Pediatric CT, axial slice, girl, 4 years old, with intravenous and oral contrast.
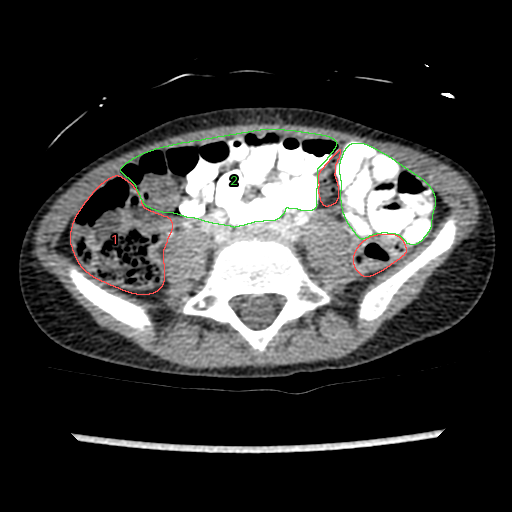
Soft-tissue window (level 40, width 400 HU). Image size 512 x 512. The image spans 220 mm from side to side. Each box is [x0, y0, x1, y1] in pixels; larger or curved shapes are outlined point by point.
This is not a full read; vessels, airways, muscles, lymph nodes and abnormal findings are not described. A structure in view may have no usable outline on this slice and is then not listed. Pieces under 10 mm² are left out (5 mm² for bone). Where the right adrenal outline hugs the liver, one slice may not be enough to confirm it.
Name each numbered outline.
1: large intestine
2: small intestine
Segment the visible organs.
| Organ or tissue | Where |
|---|---|
| Small intestine | outline 260,129 315,133 336,141 333,151 317,169 317,204 314,209 287,207 275,220 235,227 212,223 146,206 135,185 120,171 132,158 155,148; outline 351,143 364,143 379,150 430,186 435,206 431,227 421,241 409,244 399,235 386,232 361,239 349,226 341,207 339,163 343,151 |
| Large intestine | outline 115,175 133,185 145,208 167,216 172,222 163,250 164,281 153,293 131,293 93,277 80,266 70,244 70,231 76,214 92,192; [318, 149, 340, 206]; [353, 234, 406, 276] |
| Skeleton | outline 73,269 102,290 141,308 147,317 149,324 144,325 143,329 133,327 120,321 94,304 77,288 72,280 70,273; outline 254,238 275,242 290,251 308,279 329,298 283,323 261,351 229,322 183,310 186,303 205,287 219,252 234,242 with a hole 265,291 282,293 288,301 271,326 260,331 250,330 239,321 227,301 238,293; outline 450,220 453,221 455,227 453,241 450,246 417,269 404,281 391,297 385,309 377,317 370,320 360,317 361,304 365,296 413,261 431,244 445,224 |
| Outer skin contour | outline 241,107 294,107 332,114 421,144 465,169 485,197 494,228 491,272 471,310 445,331 363,365 260,380 207,379 141,371 80,355 51,339 30,314 19,279 22,243 32,219 44,202 90,163 166,122 201,112 |